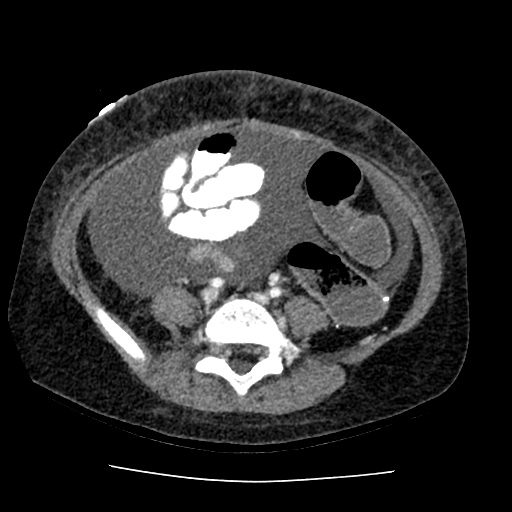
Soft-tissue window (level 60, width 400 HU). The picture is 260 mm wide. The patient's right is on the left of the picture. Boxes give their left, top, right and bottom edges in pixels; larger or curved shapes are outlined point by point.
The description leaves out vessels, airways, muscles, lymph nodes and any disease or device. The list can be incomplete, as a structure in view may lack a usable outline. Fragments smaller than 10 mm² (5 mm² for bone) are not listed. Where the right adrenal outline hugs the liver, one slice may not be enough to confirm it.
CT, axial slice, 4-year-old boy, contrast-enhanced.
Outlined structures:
[{"structure": "small intestine", "location": ["outline (218, 130) (229, 130) (238, 139) (238, 147) (229, 161) (231, 165) (254, 162) (263, 169) (263, 184) (253, 196) (260, 205) (261, 214) (245, 231) (222, 240) (200, 240) (173, 233) (160, 216) (159, 188) (163, 168) (177, 150) (185, 148) (192, 152) (200, 137)"]},
{"structure": "large intestine", "location": ["outline (198, 242) (209, 242) (224, 252) (233, 261) (233, 270) (231, 272) (226, 272) (208, 258) (205, 258) (200, 262) (188, 261) (186, 253) (193, 245)", "outline (298, 240) (317, 242) (361, 271) (389, 297) (390, 308) (387, 314) (367, 325) (338, 324) (324, 306) (300, 284) (288, 266) (286, 251)", "outline (328, 148) (344, 152) (361, 167) (361, 187) (351, 206) (368, 214) (380, 215) (386, 224) (391, 256) (381, 267) (375, 269) (359, 262) (333, 242) (322, 231) (310, 209) (302, 178) (314, 159)"]},
{"structure": "skeleton", "location": ["outline (98, 309) (101, 309) (137, 344) (143, 354) (143, 359) (140, 357) (133, 357) (110, 335) (101, 323) (97, 315)", "outline (236, 299) (245, 299) (260, 305) (275, 322) (282, 335) (299, 349) (297, 356) (289, 363) (285, 357) (281, 357) (282, 369) (279, 373) (265, 374) (243, 394) (238, 393) (221, 375) (198, 371) (195, 367) (200, 360) (210, 356) (222, 358) (236, 374) (244, 375) (268, 356) (269, 348) (259, 343) (218, 343) (211, 341) (207, 336) (206, 327) (210, 319) (224, 304)"]},
{"structure": "outer skin contour", "location": ["outline (225, 69) (271, 74) (360, 102) (407, 134) (442, 175) (457, 205) (464, 230) (469, 333) (458, 374) (435, 398) (399, 415) (332, 435) (276, 445) (236, 446) (177, 439) (110, 419) (50, 392) (29, 372) (12, 331) (9, 303) (28, 217) (49, 170) (90, 121) (102, 119) (132, 92) (176, 76)"]}]